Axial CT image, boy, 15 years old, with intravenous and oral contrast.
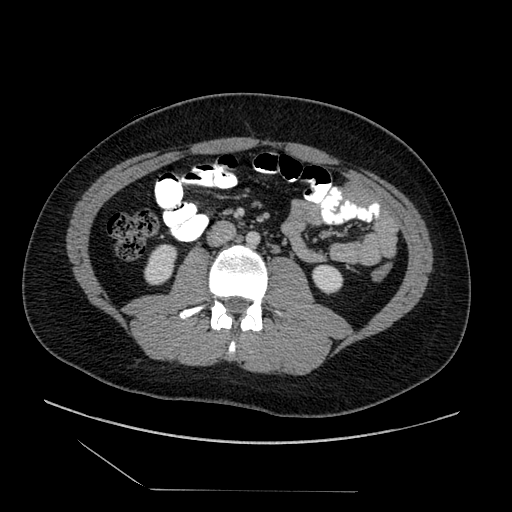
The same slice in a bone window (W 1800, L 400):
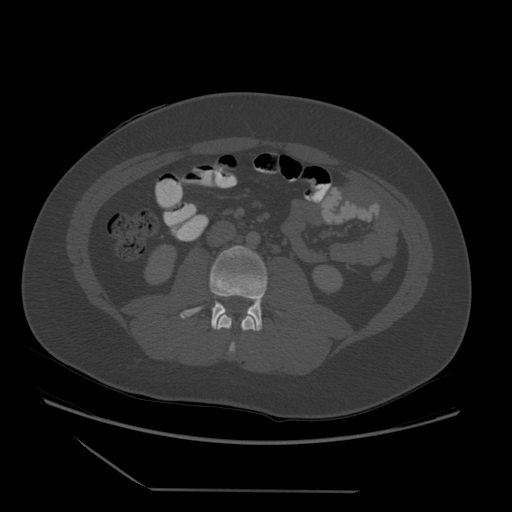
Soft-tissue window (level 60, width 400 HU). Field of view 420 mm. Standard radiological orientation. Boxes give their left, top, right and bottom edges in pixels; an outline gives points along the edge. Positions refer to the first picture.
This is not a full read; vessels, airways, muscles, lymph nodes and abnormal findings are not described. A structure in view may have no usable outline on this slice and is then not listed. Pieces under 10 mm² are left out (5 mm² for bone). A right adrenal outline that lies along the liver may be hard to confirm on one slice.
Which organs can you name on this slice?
Small bowel, large bowel, right kidney and left kidney.
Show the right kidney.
Outline (162, 244) (172, 244) (177, 250) (177, 256) (169, 277) (162, 283) (152, 285) (146, 281) (144, 273) (151, 253) (156, 247); area 6.7 cm².
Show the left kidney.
Outline (321, 264) (328, 264) (337, 269) (341, 274) (342, 284) (336, 291) (332, 293) (328, 293) (320, 289) (312, 277) (312, 271) (314, 268); area 4.7 cm².
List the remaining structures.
Small bowel: outline (222, 153) (233, 153) (239, 158) (239, 171) (236, 175) (239, 182) (228, 188) (186, 184) (183, 199) (193, 202) (197, 210) (207, 214) (210, 220) (195, 240) (176, 239) (163, 220) (162, 209) (154, 199) (153, 185) (156, 176) (165, 170) (183, 170) (193, 164) (211, 162); outline (263, 150) (282, 152) (306, 164) (323, 166) (331, 172) (337, 184) (350, 180) (375, 194) (399, 224) (394, 257) (370, 264) (334, 261) (330, 254) (333, 244) (358, 243) (374, 230) (371, 223) (353, 219) (341, 224) (306, 226) (301, 239) (312, 249) (323, 252) (327, 259) (306, 262) (299, 258) (280, 226) (290, 213) (292, 199) (301, 197) (304, 188) (299, 182) (287, 182) (277, 174) (253, 169) (253, 156); area 80.9 cm²
Large bowel: outline (141, 208) (149, 208) (155, 213) (159, 223) (158, 230) (147, 240) (146, 250) (139, 259) (130, 262) (121, 261) (115, 253) (116, 240) (108, 237) (105, 232) (106, 220) (117, 210) (133, 213); outline (387, 260) (391, 260) (393, 262) (389, 272) (381, 282) (373, 282) (368, 277) (370, 271); area 16.5 cm²
Bone: left=180, top=307, right=200, bottom=318; outline (238, 245) (248, 248) (258, 255) (267, 276) (266, 288) (260, 302) (262, 325) (257, 331) (243, 330) (240, 325) (247, 315) (247, 309) (254, 302) (252, 299) (240, 295) (219, 296) (213, 293) (209, 286) (210, 271) (218, 256) (224, 250); outline (217, 301) (225, 308) (225, 313) (232, 320) (229, 328) (220, 328) (218, 330) (214, 329) (211, 326) (211, 309); left=229, top=342, right=235, bottom=351
Body surface (skin): outline (228, 92) (306, 98) (350, 110) (401, 139) (432, 172) (451, 205) (463, 237) (471, 295) (461, 341) (446, 365) (430, 379) (390, 401) (352, 415) (326, 419) (279, 417) (221, 403) (168, 401) (115, 389) (64, 363) (37, 339) (24, 310) (22, 274) (32, 231) (55, 186) (90, 149) (129, 120) (160, 106)